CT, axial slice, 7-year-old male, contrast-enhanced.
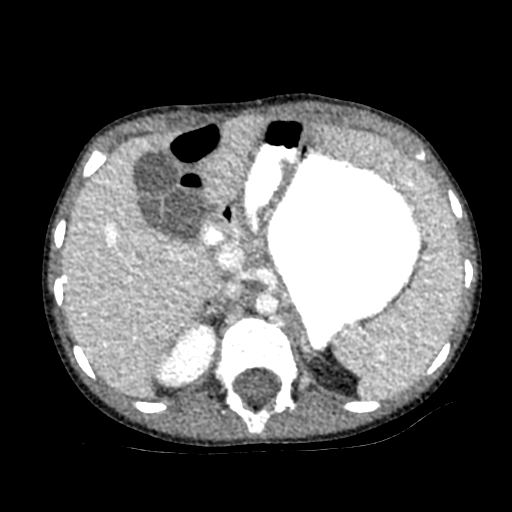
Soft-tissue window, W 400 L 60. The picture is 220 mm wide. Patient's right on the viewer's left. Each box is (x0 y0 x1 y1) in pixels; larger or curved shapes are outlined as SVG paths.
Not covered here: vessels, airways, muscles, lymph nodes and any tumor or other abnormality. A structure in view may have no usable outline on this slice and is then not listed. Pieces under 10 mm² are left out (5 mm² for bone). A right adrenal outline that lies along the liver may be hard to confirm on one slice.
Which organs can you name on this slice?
Spinal canal, liver, gallbladder, spleen, stomach, pancreas, duodenum, large intestine, right adrenal gland, left adrenal gland and right kidney.
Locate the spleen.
Outline M446 245L455 247L459 253L461 289L457 315L445 342L423 372L398 395L384 400L361 397L356 389L358 377L332 354L335 339L344 329L373 320L390 309L411 285L423 253Z.
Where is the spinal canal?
At (240 370 274 402).
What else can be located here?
- Liver: outline M172 130L178 132L167 142V149H145L133 161L131 179L138 193L137 213L154 230L206 248L213 268L204 277L206 296L201 318L186 327L168 347L157 368L155 395L145 398L124 393L107 384L72 336L64 307L63 255L76 201L88 180L110 158L115 148L135 138Z; outline M250 114L260 115L264 121L249 156L241 187L227 201L222 203L210 202L207 200L208 181L202 170V164L220 147L225 124L239 116Z; outline M309 121L372 132L415 159L430 174L443 194L455 223L458 244L425 245L418 214L410 197L373 167L316 146L308 137Z
- Gallbladder: (133 151 178 227)
- Stomach: outline M279 117L298 118L304 125L306 139L316 149L365 166L398 189L411 204L419 231L417 260L399 295L377 315L342 327L321 350L309 344L298 311L270 257L266 240L272 210L294 166L283 163L281 183L272 199L261 208L257 234L248 226L242 212V191L258 140L267 122Z
- Pancreas: (244 238 265 254)
- Duodenum: (200 203 242 246); (207 275 222 297)
- Large intestine: outline M207 122H214L220 127L217 147L199 164L205 181V200L215 207L203 218L199 239L194 241L178 237L160 228L163 197L175 186L181 173L179 164L170 154L168 144L183 130Z
- Right adrenal gland: (208 304 218 312)
- Left adrenal gland: (301 336 323 361)
- Right kidney: outline M197 324L210 325L215 332L216 349L211 365L198 380L189 385L177 388L161 385L158 376L160 366L166 354L187 329Z
- Bones: (53 279 63 304); (54 220 65 247); (74 346 94 377); (83 150 106 176); (135 401 165 413); outline M243 318H257L279 329L289 342L296 368L289 391L294 406L292 409L286 406L280 412L275 411V406L282 381L271 369L264 366L247 367L232 380L231 389L241 400L244 409L254 414L265 410L269 414L259 432H251L243 418L230 407L227 402L228 389L216 372L221 360L224 334Z; (345 401 379 412); (417 153 423 158); (427 343 449 374); (448 190 462 217); (464 260 473 287)
- Skin surface: outline M292 93L348 100L386 112L419 132L445 163L470 209L481 256L480 302L468 341L449 374L422 404L393 421L351 437L319 443L202 447L170 443L136 431L105 414L82 393L66 370L48 326L42 291L44 243L63 185L87 142L106 125L123 116L159 106L235 102Z